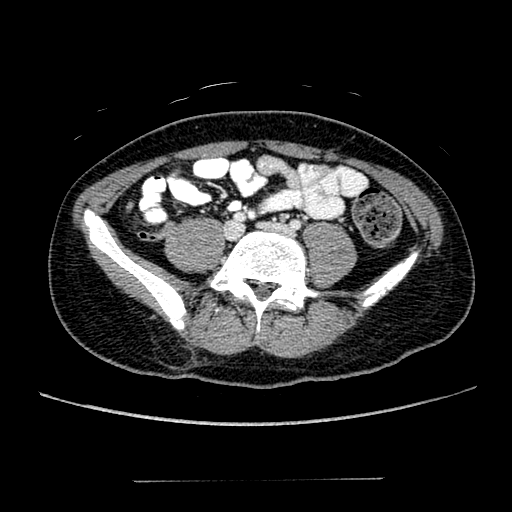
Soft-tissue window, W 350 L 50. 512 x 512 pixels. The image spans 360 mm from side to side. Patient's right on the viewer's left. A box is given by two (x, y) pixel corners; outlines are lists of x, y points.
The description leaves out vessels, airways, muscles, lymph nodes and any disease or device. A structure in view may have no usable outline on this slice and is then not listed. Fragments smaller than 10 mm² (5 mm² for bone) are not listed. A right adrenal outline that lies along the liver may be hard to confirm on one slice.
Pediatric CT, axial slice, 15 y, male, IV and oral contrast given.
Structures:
[{"structure": "small intestine", "location": ["outline (173, 169) (178, 169) (185, 178) (200, 190) (207, 193) (211, 199) (200, 205) (185, 203) (176, 199) (168, 186) (161, 194) (160, 202) (167, 215) (166, 219) (158, 224) (148, 223) (143, 218) (138, 208) (138, 203) (142, 196) (142, 185) (151, 174) (159, 173) (164, 175)", "outline (261, 155) (278, 158) (295, 169) (302, 163) (346, 165) (365, 175) (368, 183) (355, 194) (342, 197) (345, 210) (338, 218) (314, 219) (299, 209) (258, 213) (250, 218) (243, 210) (228, 210) (227, 206) (241, 201) (255, 207) (287, 184) (281, 175) (270, 175) (256, 192) (242, 197) (227, 173) (219, 178) (203, 179) (192, 172) (193, 162) (201, 158) (226, 158) (231, 161) (247, 158) (253, 164)"]},
{"structure": "large intestine", "location": ["outline (130, 199) (134, 202) (134, 212) (137, 220) (144, 229) (147, 231) (153, 231) (158, 229) (168, 220) (171, 220) (176, 224) (176, 227) (173, 232) (156, 242) (141, 239) (133, 234) (127, 227) (124, 219) (124, 207)", "(351, 187)-(402, 248)"]},
{"structure": "bones", "location": ["outline (86, 210) (91, 211) (99, 217) (115, 243) (125, 255) (174, 289) (180, 297) (185, 310) (179, 318) (184, 324) (181, 329) (173, 325) (170, 317) (155, 297) (133, 274) (90, 240) (89, 226) (84, 221)", "outline (257, 231) (268, 234) (273, 232) (292, 239) (300, 248) (305, 260) (304, 285) (316, 294) (306, 295) (301, 307) (291, 309) (285, 304) (289, 301) (287, 299) (279, 303) (276, 298) (267, 303) (259, 318) (252, 301) (246, 295) (239, 297) (228, 289) (218, 290) (210, 285) (238, 242) (244, 236) with a hole (247, 277) (274, 281) (279, 287) (260, 301) (243, 281)", "(257, 324)-(259, 330)", "outline (413, 254) (415, 254) (416, 257) (409, 269) (402, 277) (389, 289) (387, 288) (383, 294) (380, 294) (378, 298) (371, 304) (364, 305) (364, 300) (375, 293) (367, 293) (367, 291) (390, 270) (402, 264)"]},
{"structure": "skin surface", "location": ["outline (238, 110) (308, 112) (352, 125) (401, 151) (440, 186) (461, 222) (475, 275) (471, 306) (453, 333) (440, 343) (374, 373) (337, 381) (297, 383) (276, 389) (252, 389) (131, 373) (98, 359) (69, 335) (52, 304) (48, 285) (48, 253) (60, 206) (71, 186) (97, 162) (151, 130) (190, 116)"]}]